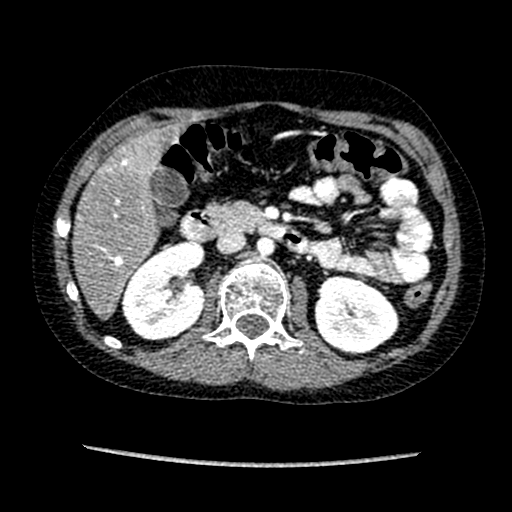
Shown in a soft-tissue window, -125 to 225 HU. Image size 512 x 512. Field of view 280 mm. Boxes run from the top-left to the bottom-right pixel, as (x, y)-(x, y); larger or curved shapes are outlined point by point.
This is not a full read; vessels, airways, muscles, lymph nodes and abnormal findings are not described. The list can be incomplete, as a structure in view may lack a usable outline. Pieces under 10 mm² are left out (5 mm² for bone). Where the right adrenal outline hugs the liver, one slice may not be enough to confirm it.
CT, axial slice, boy aged 10, IV contrast given.
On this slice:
[{"structure": "liver", "location": ["outline (176, 123) (183, 124) (182, 130) (158, 156) (147, 175) (147, 195) (158, 223) (157, 237) (128, 277) (112, 313) (102, 320) (86, 300) (74, 268) (73, 228) (80, 198) (96, 170) (122, 145) (145, 132)"]},
{"structure": "right kidney", "location": ["outline (181, 242) (194, 242) (203, 249) (200, 263) (184, 276) (188, 284) (197, 285) (202, 292) (201, 311) (195, 321) (177, 335) (164, 339) (143, 337) (132, 329) (124, 315) (124, 292) (131, 277) (145, 262)"]},
{"structure": "gallbladder", "location": ["(148, 167)-(187, 206)"]},
{"structure": "large intestine", "location": ["(155, 205)-(178, 227)", "outline (200, 121) (218, 122) (249, 132) (253, 136) (253, 141) (251, 144) (246, 144) (237, 153) (223, 150) (217, 156) (217, 165) (213, 175) (209, 178) (201, 177) (195, 184) (190, 184) (178, 170) (160, 163) (160, 158) (187, 127)", "outline (344, 131) (353, 131) (385, 141) (402, 154) (409, 171) (368, 181) (348, 171) (313, 169) (308, 158) (308, 144) (328, 132)", "(404, 280)-(432, 307)"]},
{"structure": "duodenum", "location": ["(180, 208)-(220, 242)", "outline (266, 223) (284, 224) (298, 230) (307, 239) (309, 249) (307, 252) (302, 254) (295, 253) (273, 238) (261, 233) (260, 226)"]},
{"structure": "pancreas", "location": ["(214, 201)-(264, 232)"]},
{"structure": "spinal canal", "location": ["(237, 316)-(266, 337)"]},
{"structure": "small intestine", "location": ["(288, 173)-(371, 206)", "outline (390, 178) (408, 180) (416, 186) (415, 205) (431, 225) (432, 237) (426, 250) (429, 267) (425, 276) (417, 283) (397, 284) (378, 278) (365, 278) (352, 271) (330, 271) (324, 268) (310, 253) (312, 241) (337, 236) (344, 255) (362, 256) (366, 255) (366, 248) (386, 252) (397, 244) (396, 232) (401, 221) (378, 216) (379, 210) (386, 205) (380, 197) (379, 187)"]},
{"structure": "left kidney", "location": ["outline (332, 277) (358, 280) (377, 290) (391, 304) (397, 314) (398, 325) (387, 340) (366, 352) (351, 353) (334, 347) (322, 337) (315, 322) (314, 310) (320, 296) (320, 286)"]},
{"structure": "bones", "location": ["(56, 219)-(69, 236)", "(67, 284)-(77, 299)", "(105, 337)-(120, 348)", "outline (247, 260) (250, 260) (251, 264) (265, 264) (285, 281) (289, 306) (280, 323) (284, 331) (297, 340) (297, 344) (302, 343) (300, 345) (282, 349) (277, 342) (272, 345) (262, 342) (254, 349) (251, 358) (247, 347) (240, 341) (219, 346) (203, 337) (215, 331) (222, 323) (224, 314) (219, 302) (220, 286) with a hole (248, 312) (262, 315) (270, 326) (253, 340) (247, 338) (235, 326) (237, 318)"]},
{"structure": "skin surface", "location": ["outline (206, 64) (321, 68) (365, 74) (406, 93) (432, 120) (475, 192) (483, 221) (485, 267) (479, 307) (471, 328) (457, 350) (429, 377) (397, 394) (362, 403) (292, 405) (257, 399) (180, 399) (140, 393) (109, 383) (81, 366) (54, 336) (38, 305) (31, 259) (34, 215) (50, 172) (75, 139) (127, 89) (160, 72)"]}]